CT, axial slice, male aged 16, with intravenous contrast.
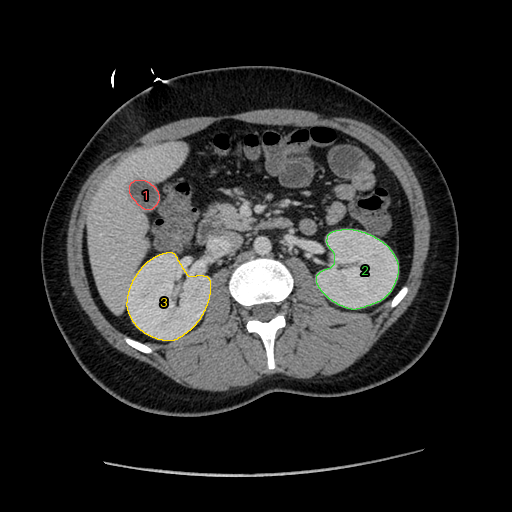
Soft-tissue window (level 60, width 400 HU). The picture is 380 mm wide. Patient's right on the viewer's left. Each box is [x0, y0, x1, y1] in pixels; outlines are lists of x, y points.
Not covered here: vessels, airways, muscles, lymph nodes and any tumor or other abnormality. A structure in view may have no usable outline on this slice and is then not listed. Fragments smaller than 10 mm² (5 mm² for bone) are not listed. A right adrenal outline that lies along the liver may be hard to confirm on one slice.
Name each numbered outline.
1: gallbladder
2: left kidney
3: right kidney
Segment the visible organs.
[{"structure": "spinal canal", "location": ["[253, 303, 274, 320]"]},
{"structure": "liver", "location": ["outline 168,141 186,144 187,152 181,163 162,179 137,178 126,187 127,196 145,217 147,247 131,278 123,310 117,315 100,294 92,272 86,225 90,202 104,178 127,156 140,148"]},
{"structure": "gallbladder", "location": ["[129, 180, 159, 209]"]},
{"structure": "pancreas", "location": ["outline 218,204 233,206 239,218 253,218 254,222 252,226 247,230 237,230 226,227 222,223 219,215 214,211 214,208"]},
{"structure": "duodenum", "location": ["[198, 215, 221, 243]", "[260, 216, 291, 229]"]},
{"structure": "small intestine", "location": ["outline 315,124 331,126 336,131 336,139 330,145 314,145 308,149 313,161 313,180 303,187 288,187 278,177 269,174 266,171 266,158 262,154 259,155 259,165 256,167 251,159 238,152 216,151 213,144 213,137 218,133 234,135 242,132 261,132 266,129 282,132 291,127 309,127", "[299, 217, 316, 236]", "outline 342,143 357,146 365,152 373,163 375,182 369,189 358,190 355,193 348,201 344,216 340,222 329,224 326,221 326,212 337,197 335,193 336,188 347,180 337,177 332,173 327,158 330,149 336,144"]},
{"structure": "large intestine", "location": ["outline 183,177 189,179 192,183 192,201 198,209 197,220 193,226 193,234 187,246 178,253 171,250 159,250 155,245 151,230 154,216 165,195 164,186 172,180", "[348, 184, 391, 236]"]},
{"structure": "right kidney", "location": ["outline 166,252 175,254 189,276 203,275 210,280 209,299 200,319 190,330 174,340 157,339 144,333 132,321 126,306 130,285 138,271 147,261"]},
{"structure": "left kidney", "location": ["outline 341,229 370,234 386,244 394,254 398,263 397,278 391,291 380,301 351,309 329,299 318,287 316,275 334,263 334,254 326,242 327,235"]},
{"structure": "bones", "location": ["[126, 339, 151, 352]", "[230, 259, 293, 305]", "outline 278,315 283,316 285,320 285,325 276,330 273,342 274,367 270,369 268,367 266,348 261,336 257,332 248,331 246,325 250,320 257,320 263,323 269,322", "[392, 288, 407, 306]"]},
{"structure": "skin surface", "location": ["outline 234,66 277,66 329,78 373,102 422,144 443,175 455,209 459,246 453,288 441,325 428,348 408,369 384,383 333,397 276,391 234,409 209,415 186,417 152,413 132,407 104,390 85,372 71,352 56,324 44,286 41,259 44,225 52,202 77,157 120,106 164,80 191,72"]}]